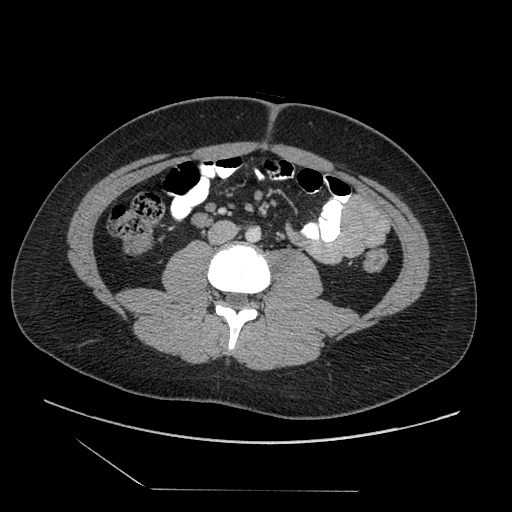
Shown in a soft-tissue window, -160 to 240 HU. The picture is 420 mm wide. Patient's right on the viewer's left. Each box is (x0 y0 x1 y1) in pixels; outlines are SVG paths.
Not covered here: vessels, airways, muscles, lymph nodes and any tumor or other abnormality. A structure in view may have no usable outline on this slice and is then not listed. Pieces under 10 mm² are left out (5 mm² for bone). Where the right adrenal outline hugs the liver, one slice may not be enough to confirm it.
Pediatric CT, axial slice, 15-year-old male, IV and oral contrast given.
Anatomy:
| Structure | Location |
|---|---|
| Small intestine | outline M236 155L243 158V164L226 179L219 176L211 179L206 200L202 204L193 207L191 212L182 219H175L169 206L171 197L159 187L165 171L170 166L187 160Z; outline M272 156L284 158L297 166L334 174L357 189L391 225L383 243L366 248L356 257H345L332 266L319 262L290 243L285 222L288 220L297 231L315 220L331 193L326 186L313 194L306 193L291 178L259 180L252 170L253 165Z |
| Large intestine | outline M144 189L158 193L165 205V213L155 229L157 240L155 247L140 257H130L123 252L121 239L110 235L106 231L107 213L114 203L121 200L129 201L137 192Z; (363 248 389 274) |
| Skeleton | (208 245 270 293); outline M217 305L228 307L232 309L236 314L243 309H254L257 312L256 316L253 319H249L243 323L237 335L235 344L231 349L228 346L230 337V327L227 320L222 315H218L216 313L215 308Z |
| Outer skin contour | outline M208 96H248L272 102H295L344 114L388 137L424 170L457 223L475 281L477 311L473 334L464 355L451 370L418 391L377 409L339 419L302 421L271 417L219 403L172 401L127 393L66 367L27 339L12 308V273L24 237L51 190L75 162L123 124L168 104Z |